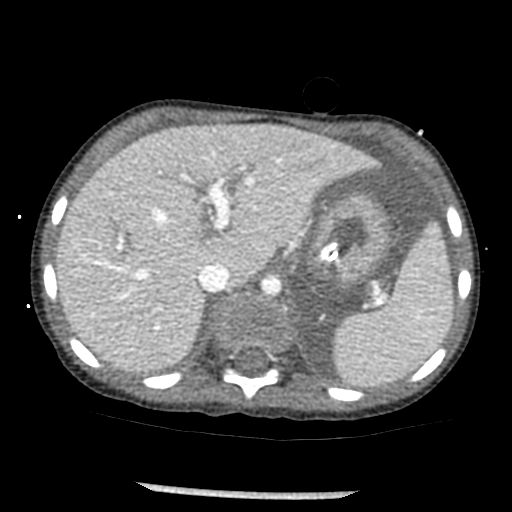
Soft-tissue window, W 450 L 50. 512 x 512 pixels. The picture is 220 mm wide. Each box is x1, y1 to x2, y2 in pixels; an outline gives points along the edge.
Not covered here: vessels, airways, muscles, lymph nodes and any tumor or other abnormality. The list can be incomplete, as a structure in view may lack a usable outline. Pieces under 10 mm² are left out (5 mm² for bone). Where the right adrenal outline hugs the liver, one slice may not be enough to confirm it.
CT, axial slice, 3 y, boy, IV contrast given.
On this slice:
Vertebral canal: x1=236 y1=345 x2=267 y2=372
Liver: outline [229, 123, 298, 128, 352, 146, 382, 166, 365, 168, 324, 185, 313, 196, 305, 222, 272, 253, 257, 273, 239, 285, 229, 286, 231, 273, 222, 264, 211, 263, 201, 267, 196, 277, 204, 294, 202, 315, 193, 345, 184, 357, 156, 369, 131, 370, 112, 365, 78, 337, 62, 308, 57, 284, 57, 251, 66, 214, 91, 176, 135, 140, 167, 128]
Spleen: outline [431, 219, 440, 227, 451, 274, 453, 312, 447, 333, 419, 367, 400, 379, 369, 387, 345, 382, 333, 362, 332, 342, 336, 328, 348, 316, 376, 311, 385, 305, 408, 253]
Stomach: outline [353, 193, 372, 194, 385, 208, 391, 230, 388, 251, 375, 272, 360, 283, 344, 285, 319, 279, 309, 272, 307, 266, 318, 217, 333, 201]
Bone: x1=43 y1=264 x2=56 y2=298; x1=52 y1=197 x2=67 y2=224; x1=70 y1=339 x2=99 y2=367; x1=144 y1=373 x2=180 y2=388; outline [228, 370, 231, 370, 234, 373, 247, 378, 263, 377, 270, 370, 275, 370, 277, 372, 277, 380, 274, 383, 266, 384, 259, 387, 250, 397, 248, 397, 240, 385, 237, 383, 225, 381, 224, 376]; x1=328 y1=387 x2=362 y2=401; x1=412 y1=349 x2=444 y2=380; x1=447 y1=207 x2=461 y2=236; x1=458 y1=270 x2=471 y2=298
Body surface (skin): outline [164, 99, 201, 100, 273, 110, 379, 115, 413, 128, 434, 146, 453, 174, 469, 210, 479, 252, 480, 290, 475, 322, 467, 344, 448, 373, 431, 390, 399, 410, 354, 421, 211, 416, 156, 411, 106, 397, 88, 388, 64, 366, 38, 320, 32, 300, 30, 262, 38, 217, 57, 177, 90, 136, 126, 110]